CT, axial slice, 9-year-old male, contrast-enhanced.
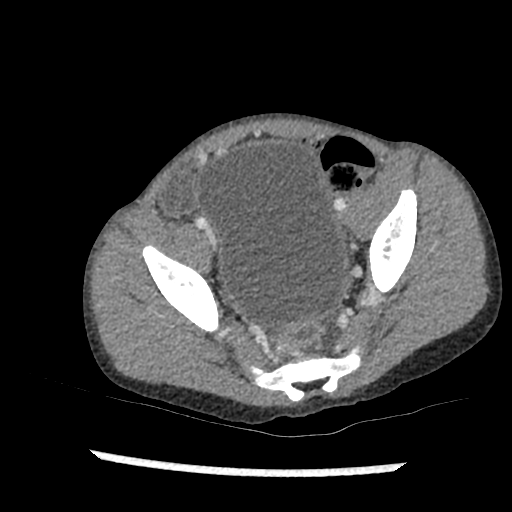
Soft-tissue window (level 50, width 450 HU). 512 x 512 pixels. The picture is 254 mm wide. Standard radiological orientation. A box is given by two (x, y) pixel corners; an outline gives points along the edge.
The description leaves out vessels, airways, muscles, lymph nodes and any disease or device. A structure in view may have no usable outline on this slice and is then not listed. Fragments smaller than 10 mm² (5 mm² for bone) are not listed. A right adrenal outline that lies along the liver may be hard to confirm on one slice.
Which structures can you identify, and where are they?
- Small intestine: outline (192, 162) (201, 167) (196, 181) (196, 199) (198, 208) (186, 217) (171, 219) (165, 216) (158, 208) (156, 195) (161, 186) (176, 171); (301, 138)-(325, 152)
- Urinary bladder: outline (260, 138) (292, 140) (312, 151) (337, 216) (349, 261) (350, 284) (342, 303) (324, 319) (296, 324) (253, 323) (236, 309) (220, 282) (218, 239) (198, 201) (199, 175) (207, 160) (218, 151)
- Large intestine: outline (312, 323) (321, 323) (324, 327) (325, 334) (319, 341) (304, 351) (295, 355) (287, 355) (278, 349) (276, 345) (276, 338) (283, 326) (305, 325); outline (338, 135) (356, 138) (365, 144) (375, 155) (377, 166) (373, 174) (358, 191) (333, 195) (329, 190) (320, 166) (318, 154) (322, 146) (330, 138)
- Bones: outline (150, 245) (165, 256) (191, 268) (206, 282) (216, 303) (218, 314) (218, 325) (214, 330) (209, 331) (201, 328) (165, 298) (154, 281) (142, 254) (143, 249); outline (354, 349) (357, 350) (356, 354) (359, 357) (359, 365) (349, 373) (341, 376) (337, 380) (334, 390) (329, 392) (323, 389) (323, 386) (330, 379) (328, 375) (308, 381) (294, 381) (291, 383) (291, 386) (303, 393) (302, 397) (295, 401) (290, 399) (282, 390) (273, 390) (258, 385) (256, 382) (258, 376) (252, 370) (253, 367) (265, 373) (270, 373) (290, 363) (296, 364) (301, 361) (319, 358) (340, 359) (350, 354); outline (408, 189) (412, 190) (416, 196) (416, 232) (412, 254) (397, 281) (387, 291) (382, 292) (376, 287) (371, 275) (369, 261) (371, 241) (379, 225) (396, 205) (402, 190)
- Skin surface: outline (264, 113) (311, 116) (358, 134) (418, 144) (444, 158) (461, 173) (487, 217) (501, 273) (497, 315) (479, 341) (445, 365) (378, 397) (306, 416) (259, 424) (218, 419) (146, 398) (120, 387) (103, 372) (90, 347) (83, 313) (84, 274) (99, 233) (118, 210) (195, 138) (231, 120)